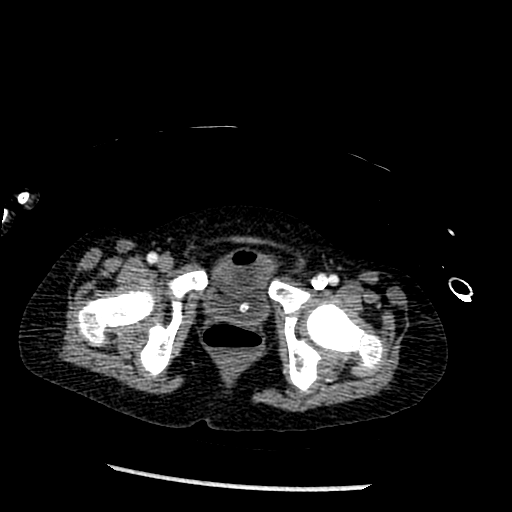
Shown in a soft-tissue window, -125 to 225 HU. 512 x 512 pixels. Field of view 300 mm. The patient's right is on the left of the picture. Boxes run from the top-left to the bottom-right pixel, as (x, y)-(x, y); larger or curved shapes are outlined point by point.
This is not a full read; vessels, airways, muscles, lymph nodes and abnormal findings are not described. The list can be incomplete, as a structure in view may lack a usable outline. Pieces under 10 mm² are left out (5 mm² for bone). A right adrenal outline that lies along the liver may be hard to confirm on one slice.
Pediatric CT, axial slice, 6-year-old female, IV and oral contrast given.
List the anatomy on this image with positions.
Upper right femur: outline (129, 293) (147, 294) (150, 296) (152, 304) (147, 314) (132, 323) (106, 325) (103, 328) (106, 343) (97, 345) (91, 342) (82, 332) (79, 325) (79, 315) (82, 308) (95, 300) (110, 299)
Rectum: outline (217, 323) (227, 323) (252, 330) (261, 335) (264, 340) (261, 353) (231, 375) (223, 373) (218, 368) (202, 343) (201, 335) (204, 329)
Bladder: outline (260, 291) (263, 292) (267, 297) (269, 313) (267, 317) (259, 323) (243, 324) (230, 318) (210, 317) (205, 313) (202, 306) (204, 300) (220, 303) (231, 303) (242, 300) (252, 292)
Large bowel: outline (239, 247) (251, 247) (273, 256) (277, 261) (275, 273) (263, 288) (247, 291) (238, 299) (220, 300) (210, 297) (208, 293) (213, 262)
Upper left femur: outline (322, 304) (337, 306) (355, 326) (380, 341) (381, 353) (374, 365) (365, 366) (364, 360) (357, 350) (331, 349) (318, 344) (311, 337) (307, 328) (308, 317) (314, 308)
Remaining bones: outline (174, 302) (179, 302) (180, 304) (179, 310) (182, 317) (181, 322) (173, 339) (168, 362) (160, 372) (153, 374) (143, 365) (141, 360) (141, 352) (149, 339) (150, 329) (156, 325) (159, 325) (165, 329) (172, 321) (174, 311) (172, 304); outline (199, 270) (203, 271) (206, 275) (207, 283) (205, 287) (200, 290) (190, 289) (180, 297) (177, 297) (173, 293) (171, 283) (176, 278) (185, 273); outline (274, 281) (279, 281) (300, 289) (309, 294) (309, 297) (297, 309) (292, 312) (286, 313) (282, 304) (270, 297) (268, 293) (270, 285); outline (287, 317) (296, 318) (294, 325) (295, 338) (298, 341) (303, 340) (320, 357) (316, 364) (316, 378) (304, 390) (295, 385) (290, 378) (289, 352) (284, 332)
Body surface (skin): outline (232, 204) (261, 206) (290, 214) (343, 250) (406, 274) (433, 305) (445, 333) (447, 361) (439, 380) (410, 407) (377, 419) (308, 431) (222, 431) (202, 424) (181, 429) (151, 425) (50, 383) (28, 368) (18, 343) (24, 309) (52, 265) (81, 236) (98, 228) (149, 230) (190, 212)